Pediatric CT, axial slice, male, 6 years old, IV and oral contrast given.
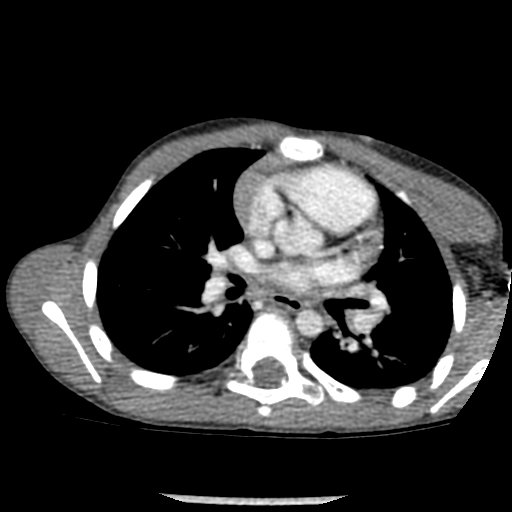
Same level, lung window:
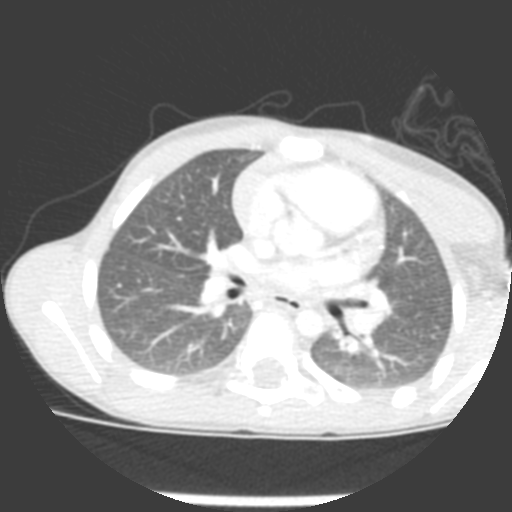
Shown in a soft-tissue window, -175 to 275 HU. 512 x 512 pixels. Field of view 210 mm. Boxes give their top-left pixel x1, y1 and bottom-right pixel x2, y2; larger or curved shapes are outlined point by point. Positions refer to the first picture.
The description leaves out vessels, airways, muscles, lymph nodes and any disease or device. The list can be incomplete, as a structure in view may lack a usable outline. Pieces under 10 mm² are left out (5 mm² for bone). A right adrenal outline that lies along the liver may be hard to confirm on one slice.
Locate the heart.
Outline [299, 160, 324, 160, 354, 170, 371, 183, 379, 199, 382, 229, 375, 253, 356, 277, 340, 285, 324, 289, 283, 286, 263, 271, 250, 247, 248, 211, 256, 186, 275, 168].
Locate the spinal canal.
Outline [267, 358, 277, 360, 283, 366, 284, 375, 282, 380, 277, 385, 262, 386, 258, 384, 254, 378, 253, 370, 255, 364, 258, 361].
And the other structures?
Right lung: outline [218, 148, 248, 148, 257, 150, 260, 155, 241, 173, 233, 188, 232, 204, 242, 231, 241, 239, 222, 249, 211, 246, 207, 251, 211, 271, 201, 294, 201, 309, 219, 314, 230, 305, 245, 304, 251, 311, 251, 318, 239, 343, 216, 365, 185, 374, 154, 371, 122, 353, 103, 326, 97, 304, 100, 261, 116, 230, 153, 186, 190, 158]
Thymus: outline [272, 154, 279, 156, 281, 161, 278, 164, 268, 168, 257, 179, 249, 193, 244, 216, 242, 219, 239, 219, 236, 215, 234, 205, 234, 187, 238, 177, 247, 168, 266, 156]
Esophagus: x1=264 y1=291 x2=303 y2=311
Left lung: outline [323, 335, 327, 335, 334, 340, 342, 354, 341, 358, 335, 364, 328, 367, 323, 367, 316, 362, 312, 356, 311, 350, 314, 343]; x1=359 y1=354 x2=379 y2=370; outline [386, 194, 410, 209, 423, 225, 437, 249, 451, 290, 451, 322, 443, 348, 426, 372, 408, 381, 397, 381, 387, 374, 379, 361, 384, 354, 372, 336, 393, 312, 393, 303, 371, 275, 386, 246, 383, 206]
Bones: outline [47, 301, 52, 301, 61, 310, 70, 330, 99, 376, 100, 381, 97, 382, 93, 378, 80, 357, 76, 347, 66, 333, 42, 311, 42, 306]; x1=82 y1=261 x2=96 y2=307; x1=89 y1=325 x2=111 y2=360; outline [146, 180, 151, 181, 147, 190, 124, 219, 118, 225, 114, 226, 113, 220, 118, 208, 132, 191]; outline [134, 370, 142, 370, 170, 376, 174, 378, 173, 384, 171, 387, 163, 390, 145, 387, 137, 383, 132, 378, 131, 374]; outline [262, 314, 274, 314, 285, 323, 291, 337, 290, 348, 296, 359, 297, 371, 302, 377, 323, 389, 323, 399, 319, 403, 314, 405, 294, 396, 270, 404, 262, 403, 252, 397, 232, 391, 227, 386, 230, 381, 236, 381, 267, 390, 279, 388, 283, 379, 288, 380, 284, 365, 273, 356, 265, 356, 254, 363, 250, 369, 251, 382, 240, 367, 239, 360, 247, 346, 250, 329]; x1=258 y1=406 x2=270 y2=415; outline [287, 137, 314, 140, 321, 146, 321, 154, 313, 159, 308, 158, 296, 160, 286, 157, 280, 149, 280, 144]; outline [305, 353, 320, 370, 337, 382, 356, 392, 359, 398, 352, 402, 343, 402, 335, 400, 318, 379, 304, 366, 303, 355]; x1=392 y1=387 x2=415 y2=407; x1=398 y1=192 x2=407 y2=201; outline [482, 359, 486, 360, 486, 365, 480, 377, 446, 400, 436, 411, 432, 412, 430, 409, 454, 387, 477, 362]; x1=431 y1=355 x2=453 y2=388; x1=453 y1=285 x2=466 y2=331
Skin surface: outline [227, 117, 263, 118, 377, 138, 444, 167, 477, 190, 491, 205, 510, 254, 510, 306, 479, 380, 460, 408, 447, 420, 430, 427, 391, 434, 307, 438, 149, 425, 96, 407, 59, 382, 33, 354, 2, 298, 4, 284, 14, 267, 33, 250, 84, 228, 99, 212, 131, 162, 152, 143, 186, 126]